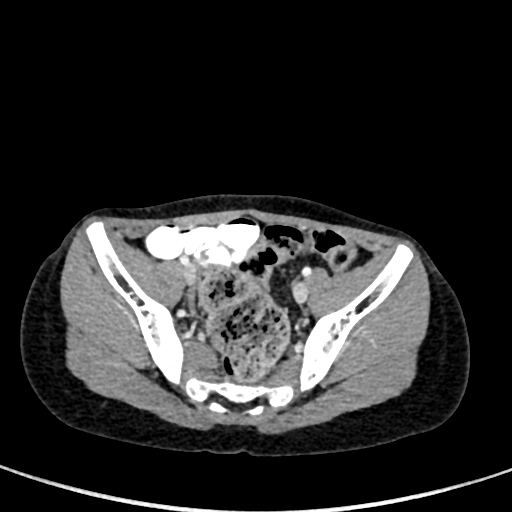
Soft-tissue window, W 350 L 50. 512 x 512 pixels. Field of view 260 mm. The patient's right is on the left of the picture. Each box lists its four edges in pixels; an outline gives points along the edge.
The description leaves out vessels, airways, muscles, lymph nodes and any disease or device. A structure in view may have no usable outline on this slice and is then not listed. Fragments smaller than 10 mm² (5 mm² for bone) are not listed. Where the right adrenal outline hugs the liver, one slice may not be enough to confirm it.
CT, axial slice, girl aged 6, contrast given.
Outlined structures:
- Small intestine: outline (244, 215) (251, 216) (259, 222) (259, 235) (247, 248) (245, 256) (231, 265) (213, 263) (200, 269) (186, 254) (163, 259) (151, 253) (144, 244) (147, 234) (164, 223) (211, 227); about 10.5 cm² on this slice
- Large intestine: outline (274, 223) (304, 229) (333, 229) (356, 245) (356, 257) (341, 270) (330, 268) (316, 252) (296, 254) (275, 266) (268, 280) (270, 293) (288, 316) (289, 337) (272, 335) (247, 354) (222, 354) (213, 346) (206, 332) (206, 314) (197, 294) (198, 274) (211, 265) (230, 267) (239, 263) (260, 237) (262, 229); about 25.4 cm² on this slice
- Rectum: outline (273, 337) (285, 338) (287, 339) (288, 344) (285, 351) (263, 378) (252, 383) (235, 383) (230, 381) (224, 375) (221, 369) (221, 356) (235, 353) (246, 356) (260, 344); about 4.8 cm² on this slice
- Skeleton: outline (94, 222) (102, 223) (115, 254) (140, 289) (169, 312) (182, 348) (177, 383) (170, 380) (156, 364) (133, 308) (102, 271) (86, 231); outline (192, 378) (200, 382) (209, 383) (214, 381) (217, 383) (229, 383) (253, 388) (261, 386) (264, 388) (274, 389) (282, 386) (288, 386) (292, 390) (292, 395) (285, 404) (277, 406) (273, 406) (270, 403) (270, 400) (262, 393) (245, 401) (236, 401) (216, 392) (209, 393) (204, 399) (199, 401) (191, 397) (186, 388) (187, 382); left=210, top=403, right=225, bottom=412; left=248, top=407, right=261, bottom=414; outline (401, 244) (410, 250) (412, 257) (397, 283) (380, 303) (352, 326) (323, 377) (311, 387) (302, 390) (300, 376) (304, 348) (317, 322) (325, 315) (345, 307) (363, 292) (387, 265)
- Outer skin contour: outline (213, 194) (304, 198) (395, 228) (418, 242) (453, 290) (467, 327) (469, 373) (463, 396) (454, 412) (433, 429) (378, 447) (336, 456) (293, 459) (259, 459) (240, 454) (181, 453) (135, 447) (88, 435) (55, 417) (32, 389) (24, 372) (19, 346) (24, 302) (41, 264) (71, 228) (91, 212)